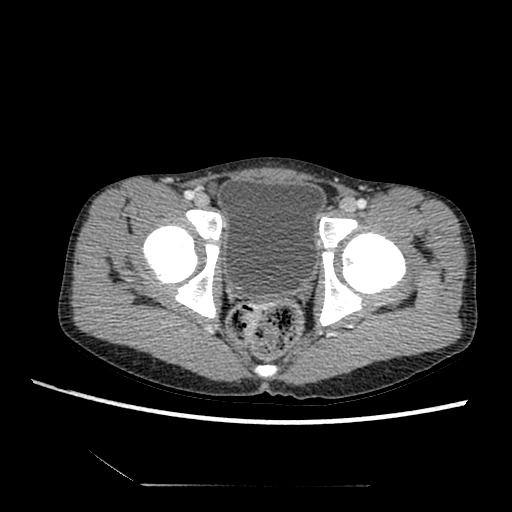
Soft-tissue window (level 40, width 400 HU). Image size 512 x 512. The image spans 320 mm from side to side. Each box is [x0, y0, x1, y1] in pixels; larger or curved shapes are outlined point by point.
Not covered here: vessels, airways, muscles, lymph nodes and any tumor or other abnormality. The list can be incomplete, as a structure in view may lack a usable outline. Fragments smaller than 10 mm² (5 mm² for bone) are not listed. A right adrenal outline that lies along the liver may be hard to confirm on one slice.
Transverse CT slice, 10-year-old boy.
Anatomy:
- Right femoral head: [143, 226, 195, 282]; about 9.3 cm² on this slice
- Urinary bladder: outline 238,177 308,182 325,194 325,204 315,228 319,254 317,266 299,292 250,297 239,293 228,283 223,249 226,217 218,200 218,190 224,181; about 42.2 cm² on this slice
- Rectum: outline 280,298 294,299 301,305 306,317 306,328 297,343 283,356 272,361 261,361 230,337 226,329 226,316 232,307 242,301 262,304; about 15.2 cm² on this slice
- Left femoral head: outline 369,233 379,235 390,241 398,250 405,265 405,272 399,280 378,291 363,291 355,288 343,273 345,249 355,238; about 11.2 cm² on this slice
- Other bones: outline 206,244 216,245 219,249 212,280 212,299 215,308 215,314 213,317 204,316 179,302 175,298 178,293 177,289 186,284 205,267 207,259 205,250; [186, 209, 222, 240]; [256, 365, 276, 376]; [319, 217, 357, 248]; outline 328,251 333,252 334,255 333,267 336,277 340,283 361,298 361,308 349,313 333,323 322,325 319,319 322,312 325,293 325,274 322,254
- Outer skin contour: outline 258,157 302,160 356,178 414,186 439,194 453,203 464,216 475,246 477,321 466,348 400,383 354,397 329,400 273,395 224,397 199,395 151,383 102,361 65,334 59,321 58,301 66,251 81,209 96,192 131,176 175,174